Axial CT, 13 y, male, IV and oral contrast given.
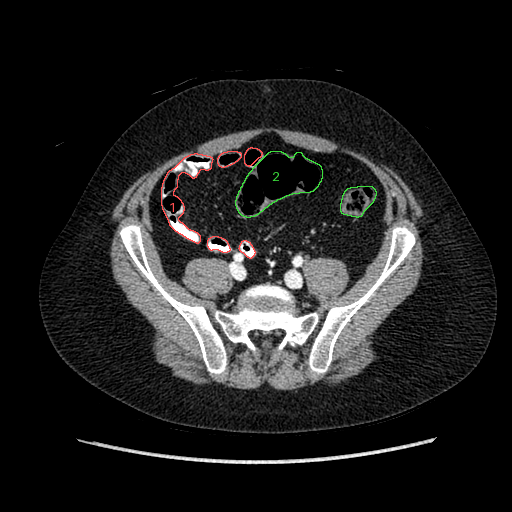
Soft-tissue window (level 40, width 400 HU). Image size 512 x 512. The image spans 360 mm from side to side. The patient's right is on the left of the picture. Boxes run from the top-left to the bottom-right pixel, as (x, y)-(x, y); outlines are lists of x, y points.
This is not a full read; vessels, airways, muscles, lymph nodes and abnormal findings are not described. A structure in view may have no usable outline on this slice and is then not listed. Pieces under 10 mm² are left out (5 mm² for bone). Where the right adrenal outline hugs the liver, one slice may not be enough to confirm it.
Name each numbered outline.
1: small intestine
2: large intestine
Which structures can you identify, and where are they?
- Small intestine: outline (194, 153) (212, 157) (211, 168) (208, 170) (201, 169) (194, 178) (182, 172) (178, 176) (177, 187) (173, 194) (181, 200) (184, 206) (183, 213) (178, 219) (189, 229) (200, 235) (200, 241) (198, 243) (186, 238) (169, 225) (161, 205) (161, 187) (167, 172) (184, 157); (207, 236)-(230, 252); (217, 151)-(241, 167); (238, 240)-(255, 258); (244, 147)-(262, 166)
- Large intestine: outline (270, 151) (281, 151) (289, 157) (296, 152) (301, 152) (306, 158) (321, 166) (321, 181) (313, 191) (287, 195) (254, 216) (243, 216) (235, 205) (238, 191) (248, 173); (340, 186)-(376, 217)
- Bones: outline (128, 226) (139, 227) (147, 264) (162, 288) (180, 303) (190, 306) (201, 306) (205, 310) (209, 322) (219, 337) (225, 352) (225, 365) (221, 372) (215, 373) (209, 370) (202, 355) (198, 339) (190, 325) (144, 275) (133, 260) (120, 235) (122, 229); outline (245, 309) (264, 313) (285, 312) (295, 318) (315, 313) (317, 314) (317, 322) (301, 344) (294, 342) (293, 345) (288, 340) (281, 348) (279, 346) (286, 335) (286, 331) (283, 328) (268, 330) (251, 329) (247, 332) (247, 336) (255, 348) (252, 349) (244, 342) (234, 342) (229, 339) (223, 331) (222, 325) (216, 320) (217, 310) (227, 314) (238, 315); outline (258, 286) (278, 287) (284, 290) (289, 296) (289, 298) (286, 300) (274, 295) (266, 294) (257, 294) (255, 296) (251, 294) (247, 295) (249, 290); outline (396, 228) (406, 228) (414, 237) (413, 245) (407, 255) (342, 328) (334, 343) (331, 360) (326, 369) (321, 372) (313, 370) (310, 366) (310, 355) (329, 311) (333, 307) (341, 307) (357, 301) (377, 281) (388, 259) (392, 233)
- Skin surface: outline (222, 78) (306, 78) (350, 89) (394, 117) (429, 156) (483, 245) (493, 271) (497, 297) (495, 322) (484, 354) (474, 369) (448, 392) (397, 417) (357, 427) (306, 434) (234, 433) (176, 425) (145, 415) (91, 385) (58, 354) (42, 321) (40, 277) (52, 244) (91, 177) (112, 145) (144, 113) (180, 90)